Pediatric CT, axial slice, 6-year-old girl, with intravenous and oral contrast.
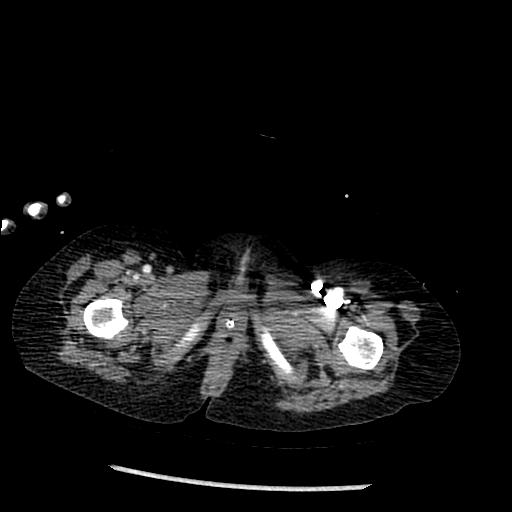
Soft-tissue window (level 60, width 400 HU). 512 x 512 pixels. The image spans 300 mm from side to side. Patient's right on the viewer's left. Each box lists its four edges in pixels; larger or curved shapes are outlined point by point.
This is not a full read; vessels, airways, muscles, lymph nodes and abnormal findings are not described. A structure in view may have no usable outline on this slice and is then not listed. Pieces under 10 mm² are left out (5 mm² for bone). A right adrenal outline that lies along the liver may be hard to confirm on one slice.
Structures:
Rectum: left=208, top=332, right=243, bottom=355; area 2.4 cm²
Upper right femur: left=84, top=299, right=127, bottom=337; area 4.6 cm²
Upper left femur: left=338, top=326, right=383, bottom=369; area 4.8 cm²
Remaining bones: left=184, top=325, right=197, bottom=340; outline (265, 333) (268, 333) (270, 335) (280, 353) (288, 363) (291, 369) (289, 372) (287, 373) (281, 368) (270, 356) (268, 350) (264, 346) (262, 341) (262, 335)
Body surface (skin): outline (108, 224) (161, 230) (188, 251) (215, 236) (242, 232) (270, 236) (282, 242) (303, 262) (313, 265) (350, 258) (402, 268) (431, 293) (451, 319) (459, 339) (459, 362) (455, 373) (449, 384) (428, 401) (408, 405) (365, 423) (295, 433) (237, 427) (220, 423) (202, 413) (165, 425) (147, 423) (69, 393) (33, 373) (24, 362) (12, 330) (14, 305) (24, 285) (61, 248) (77, 236)